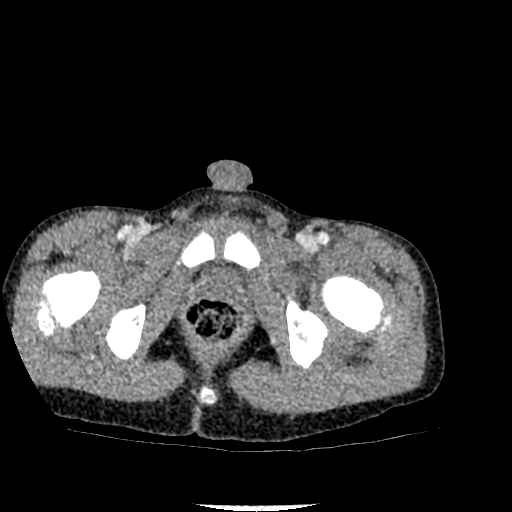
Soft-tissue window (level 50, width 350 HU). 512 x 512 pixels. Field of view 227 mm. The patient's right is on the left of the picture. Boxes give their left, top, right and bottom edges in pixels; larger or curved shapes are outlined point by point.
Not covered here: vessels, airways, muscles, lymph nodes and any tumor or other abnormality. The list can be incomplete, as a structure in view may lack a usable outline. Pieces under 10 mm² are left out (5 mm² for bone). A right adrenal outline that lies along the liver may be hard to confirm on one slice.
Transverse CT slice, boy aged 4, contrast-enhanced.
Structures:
Right proximal femur at outline (77, 271) (93, 271) (95, 273) (100, 285) (95, 301) (82, 316) (67, 327) (63, 327) (51, 315) (53, 331) (46, 335) (38, 326) (39, 323) (36, 316) (40, 307) (38, 301) (46, 302) (48, 300) (42, 291) (42, 287) (45, 281) (53, 276); about 5.3 cm² on this slice. The rectum is at outline (204, 295) (224, 296) (236, 301) (245, 310) (248, 318) (247, 326) (240, 337) (223, 351) (213, 355) (205, 355) (197, 349) (189, 338) (182, 320) (184, 306) (190, 300); about 6.0 cm² on this slice. Urinary bladder at left=203, top=266, right=237, bottom=283; about 1.0 cm² on this slice. The prostate is at left=204, top=282, right=233, bottom=294. Left proximal femur at left=323, top=277, right=382, bottom=331; left=382, top=315, right=390, bottom=329; about 4.8 cm² on this slice. Other bones: left=106, top=304, right=145, bottom=359; left=181, top=232, right=214, bottom=267; left=224, top=232, right=260, bottom=268; left=286, top=301, right=327, bottom=368. Outer skin contour: outline (224, 161) (241, 165) (263, 192) (298, 211) (370, 223) (398, 234) (419, 251) (437, 289) (444, 346) (443, 371) (438, 384) (428, 395) (348, 427) (274, 444) (151, 435) (70, 419) (49, 404) (24, 363) (1, 302) (1, 280) (24, 239) (50, 216) (71, 208) (160, 206) (198, 186) (215, 165).